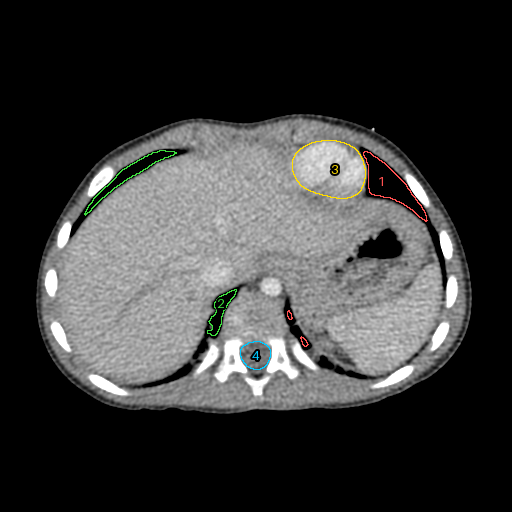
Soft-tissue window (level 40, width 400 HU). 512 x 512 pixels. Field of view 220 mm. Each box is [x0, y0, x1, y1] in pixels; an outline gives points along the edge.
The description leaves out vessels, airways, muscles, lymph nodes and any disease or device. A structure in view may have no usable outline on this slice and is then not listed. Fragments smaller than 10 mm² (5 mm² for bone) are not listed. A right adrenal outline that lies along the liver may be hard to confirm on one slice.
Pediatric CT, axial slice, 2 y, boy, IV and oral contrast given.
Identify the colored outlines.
1: left lung
2: right lung
3: heart
4: spinal canal
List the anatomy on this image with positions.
The liver is at outline 240,144 282,147 288,155 292,179 309,194 340,201 358,197 381,201 356,237 324,255 306,259 277,250 259,255 254,261 255,275 252,279 221,289 213,295 196,347 173,371 136,382 119,381 98,372 74,345 61,311 60,269 72,238 108,197 151,167 198,150. Right lung: outline 159,150 174,151 176,153 156,161 139,173 128,178 103,197 89,212 85,215 84,214 93,198 122,169 144,156; [207, 289, 236, 335]. Spinal canal at [240, 341, 270, 369]. Left lung at [300, 336, 308, 346]; outline 364,151 370,152 384,162 406,184 424,210 426,221 402,203 389,197 374,195 369,192 368,165 363,155. The heart is at outline 321,140 344,142 358,151 363,160 365,178 361,190 357,194 347,198 330,197 310,191 296,180 292,171 292,159 295,153 303,146. Stomach: outline 388,204 400,206 423,224 428,251 421,265 406,285 386,297 339,311 323,321 310,320 296,299 294,288 299,274 309,265 355,241 376,211. Left kidney at [320, 338, 334, 350]. Spleen at outline 429,263 438,267 441,278 438,307 429,332 420,345 396,366 381,373 365,371 332,335 328,324 341,314 397,296. Skeleton: [45, 270, 57, 296]; [51, 322, 70, 351]; [57, 222, 70, 247]; [88, 167, 112, 195]; [89, 375, 126, 395]; [197, 345, 217, 372]; outline 233,339 238,339 241,342 239,346 239,358 244,365 246,371 244,373 233,370 227,375 227,377 223,381 220,381 215,375 220,371 221,366 224,363 224,346 227,341; [246, 377, 268, 395]; outline 271,339 282,340 289,365 297,372 297,374 294,377 289,377 281,369 277,369 273,372 269,372 267,370 272,355 272,347 269,342; [293, 344, 315, 369]; [373, 366, 412, 387]; [406, 174, 428, 205]; [431, 322, 448, 349]; [440, 231, 452, 258]; [446, 276, 457, 307]. The outer skin contour is at outline 291,114 330,116 372,130 409,160 438,199 459,238 470,280 469,320 453,354 430,376 399,393 372,403 344,408 235,413 126,409 99,401 77,387 58,368 44,344 37,318 36,286 46,242 88,173 118,147 178,121 255,121.